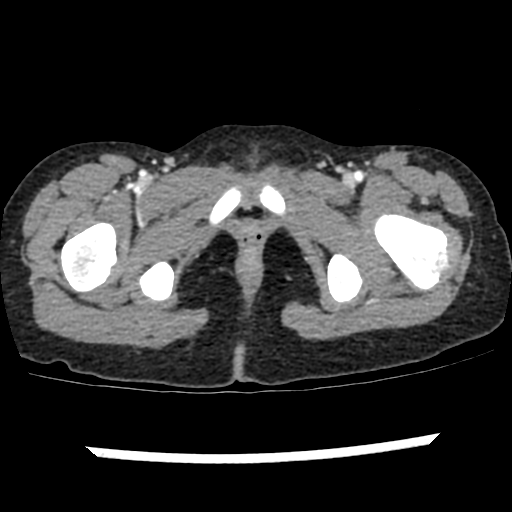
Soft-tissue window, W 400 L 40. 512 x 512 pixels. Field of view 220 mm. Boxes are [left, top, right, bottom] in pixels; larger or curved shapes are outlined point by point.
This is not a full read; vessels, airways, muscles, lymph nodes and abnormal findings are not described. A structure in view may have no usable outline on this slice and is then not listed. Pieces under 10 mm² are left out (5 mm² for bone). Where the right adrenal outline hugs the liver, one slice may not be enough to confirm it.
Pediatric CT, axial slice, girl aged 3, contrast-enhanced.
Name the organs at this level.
Upper right femur, rectum and upper left femur.
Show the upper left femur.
Outline 385,215 397,215 430,226 445,236 447,262 438,279 431,286 426,288 417,286 379,243 375,235 376,224 379,218.
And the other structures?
- Upper right femur: outline 99,223 110,225 114,231 116,258 103,282 91,289 80,291 75,289 66,277 62,264 62,249 69,240
- Rectum: [242, 248, 257, 274]
- Remaining bones: outline 158,262 165,262 168,264 173,271 174,276 171,292 166,298 162,300 155,300 147,296 142,291 139,283 140,278; outline 232,188 236,189 240,193 239,202 225,217 216,223 213,223 210,220 210,215 213,207 219,199 228,190; [260, 186, 285, 213]; outline 336,254 340,254 347,258 358,269 359,275 362,280 358,292 347,301 339,302 334,299 329,292 327,283 327,270 330,260
- Body surface (skin): outline 236,124 290,126 350,145 418,145 440,150 461,161 487,190 499,220 510,235 511,272 507,298 510,303 497,325 473,341 412,365 283,385 242,384 194,389 125,383 81,375 27,357 16,342 1,303 4,299 0,240 1,210 28,172 50,154 83,142 123,141 170,148 210,129